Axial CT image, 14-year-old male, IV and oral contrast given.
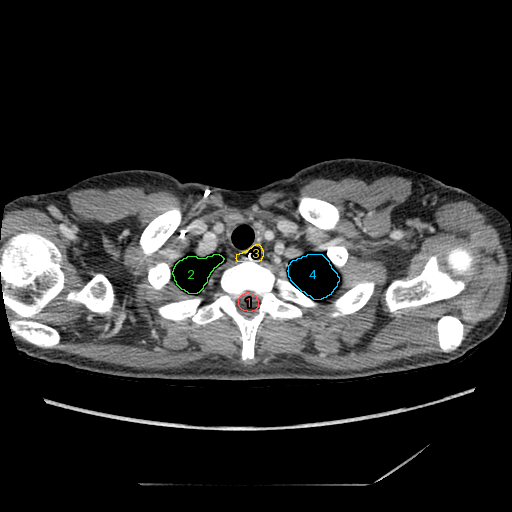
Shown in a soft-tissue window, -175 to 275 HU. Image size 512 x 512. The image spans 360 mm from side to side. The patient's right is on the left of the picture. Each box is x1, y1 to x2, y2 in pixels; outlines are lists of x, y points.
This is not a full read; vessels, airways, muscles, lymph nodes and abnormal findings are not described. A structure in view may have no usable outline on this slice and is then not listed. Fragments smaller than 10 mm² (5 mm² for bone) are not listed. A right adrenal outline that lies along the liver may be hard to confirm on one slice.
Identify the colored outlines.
1: spinal canal
2: right lung
3: esophagus
4: left lung
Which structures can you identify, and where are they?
- Spinal canal: outline [246, 292, 252, 293, 256, 296, 258, 300, 258, 307, 255, 310, 247, 311, 239, 307, 238, 298]
- Right lung: outline [213, 254, 219, 254, 224, 259, 213, 269, 207, 278, 207, 282, 199, 292, 188, 293, 176, 284, 172, 271, 175, 264, 179, 260, 187, 256, 205, 258]
- Left lung: outline [307, 254, 322, 254, 329, 261, 331, 267, 339, 277, 337, 286, 331, 294, 321, 299, 313, 299, 301, 291, 288, 276, 287, 270, 290, 262]
- Esophagus: outline [255, 244, 259, 244, 263, 250, 263, 256, 261, 260, 236, 260, 236, 254, 244, 252]
- Bones: outline [28, 233, 48, 240, 61, 255, 59, 269, 64, 278, 63, 287, 36, 313, 25, 318, 56, 331, 59, 339, 50, 346, 36, 344, 20, 336, 11, 326, 13, 322, 25, 318, 12, 313, 5, 303, 2, 256, 13, 238]; outline [98, 274, 102, 275, 111, 285, 113, 301, 109, 311, 93, 311, 84, 303, 81, 302, 78, 304, 73, 304, 67, 298, 71, 292, 77, 293, 81, 291]; outline [171, 209, 176, 209, 179, 212, 179, 224, 171, 235, 155, 251, 153, 251, 150, 254, 146, 254, 140, 243, 140, 239, 144, 230, 154, 219]; outline [160, 263, 167, 264, 170, 275, 167, 282, 159, 289, 156, 289, 149, 282, 148, 273, 151, 268, 155, 267]; outline [250, 260, 271, 272, 274, 280, 270, 292, 276, 298, 284, 299, 279, 279, 288, 282, 314, 304, 304, 306, 286, 299, 288, 304, 301, 312, 300, 316, 290, 318, 274, 318, 266, 311, 255, 333, 252, 358, 242, 358, 243, 342, 239, 326, 221, 307, 219, 310, 222, 315, 206, 325, 196, 323, 192, 316, 174, 320, 160, 313, 160, 308, 171, 303, 198, 299, 199, 309, 226, 295, 234, 303, 236, 311, 245, 319, 251, 320, 260, 312, 263, 297, 250, 289, 234, 296, 224, 290, 221, 283, 228, 269]; outline [303, 198, 315, 198, 334, 206, 338, 211, 338, 219, 334, 226, 329, 229, 321, 229, 305, 219, 299, 211, 299, 206]; outline [333, 246, 344, 247, 348, 254, 346, 262, 341, 266, 335, 264, 327, 254, 328, 249]; outline [365, 282, 373, 283, 372, 293, 367, 301, 354, 312, 340, 314, 335, 303, 346, 292, 357, 284]; outline [433, 256, 436, 259, 438, 269, 454, 282, 462, 282, 464, 285, 463, 288, 455, 295, 447, 298, 391, 311, 386, 300, 388, 288, 395, 281, 407, 281, 418, 276, 423, 271, 429, 259]; outline [444, 316, 451, 316, 456, 318, 463, 327, 462, 338, 459, 343, 453, 348, 449, 348, 446, 350, 444, 350, 440, 346, 437, 330, 438, 322]; outline [456, 249, 464, 250, 471, 258, 469, 267, 460, 273, 453, 268, 448, 261, 450, 253]
- Skin surface: outline [344, 158, 384, 162, 425, 174, 481, 200, 510, 223, 509, 298, 499, 325, 478, 346, 444, 365, 376, 377, 195, 381, 120, 377, 45, 363, 27, 356, 16, 343, 2, 300, 0, 280, 1, 216, 14, 200, 56, 192, 94, 176, 128, 170, 160, 172, 185, 182, 229, 190, 252, 190, 308, 166]